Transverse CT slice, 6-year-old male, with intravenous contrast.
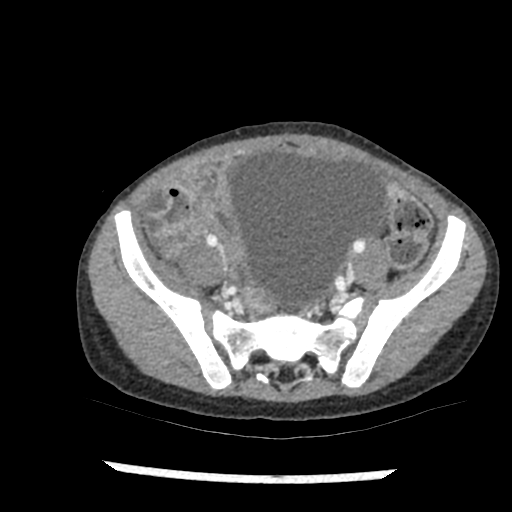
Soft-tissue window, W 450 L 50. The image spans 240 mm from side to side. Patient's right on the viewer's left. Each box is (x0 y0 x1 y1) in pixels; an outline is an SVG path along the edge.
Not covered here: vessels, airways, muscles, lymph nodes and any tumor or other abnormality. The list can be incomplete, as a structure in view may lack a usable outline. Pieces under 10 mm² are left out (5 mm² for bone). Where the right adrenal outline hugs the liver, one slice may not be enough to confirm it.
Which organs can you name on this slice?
Small bowel, bladder and large bowel.
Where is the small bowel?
Outline M223 155L229 157L220 170L221 188L242 268L238 271L230 263L222 242L213 231L176 259L166 258L152 245L142 226L139 205L143 195L183 166Z.
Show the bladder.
Outline M268 148L322 156H354L375 166L387 186L388 213L383 231L374 238L358 239L352 245L329 296L303 308L278 305L248 280L228 210L222 182L225 164L246 150Z.
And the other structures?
Large bowel: (242 284 277 317); outline M389 177L396 180L419 200L430 211L434 219L426 253L418 263L406 270H398L391 265L384 244V237L388 232L390 211L387 179Z
Bone: outline M121 211L129 213L137 243L157 278L171 291L199 303L204 329L230 376L226 386L217 389L210 385L176 325L127 272L122 260L115 222V216Z; outline M355 298L362 300L361 309L353 319L355 336L340 352L337 366L332 372L320 364L313 351H307L298 359L289 361L275 359L261 348L252 350L246 362L240 368H235L225 347L213 336L212 316L216 312L243 323L274 316H296L328 325L340 315L344 305Z; (258 374 266 381); outline M451 216L458 218L465 225L456 267L438 288L420 301L394 328L366 379L357 387L346 385L342 380L346 365L371 313L381 300L405 294L424 276L438 254L446 233L448 218Z
Body surface (skin): outline M277 121L323 122L355 132L439 182L476 214L493 241L499 265L497 303L480 344L464 367L439 386L392 407L337 419L292 422L205 417L150 403L117 389L90 365L78 329L76 278L80 255L90 231L120 192L176 152L228 130Z